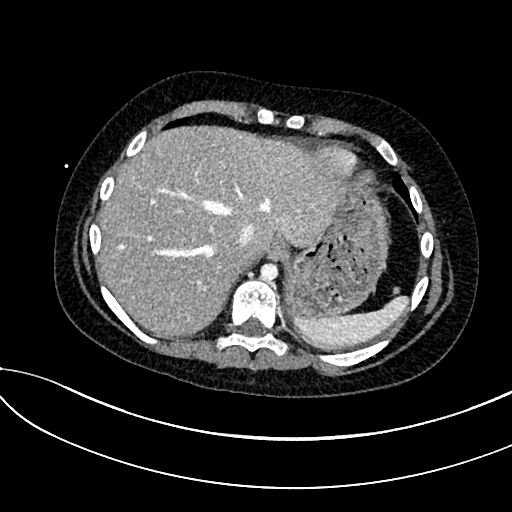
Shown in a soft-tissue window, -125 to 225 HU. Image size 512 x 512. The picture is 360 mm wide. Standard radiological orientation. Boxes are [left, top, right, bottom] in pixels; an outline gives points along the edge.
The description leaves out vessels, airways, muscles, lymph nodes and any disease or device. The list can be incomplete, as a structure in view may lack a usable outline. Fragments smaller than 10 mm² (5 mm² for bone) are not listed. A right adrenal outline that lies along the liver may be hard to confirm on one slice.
CT, axial slice, male aged 12, contrast given.
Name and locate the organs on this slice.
Spinal canal at [242, 318, 263, 336]. Left lung: outline 394,174 397,174 405,185 409,194 409,203 407,203 394,189 392,184 392,178. The heart is at [310, 145, 378, 185]. The esophagus is at [268, 246, 284, 261]. Liver: outline 184,126 225,127 294,144 341,186 341,193 310,243 297,247 276,230 264,250 233,281 217,316 198,331 171,335 141,325 108,287 100,257 100,214 120,172 146,143 157,134. Spleen at outline 400,296 407,296 409,299 401,314 379,334 355,345 333,346 313,341 301,334 293,324 294,317 315,319 376,311; [393, 286, 400, 293]. Stomach at outline 345,186 372,187 379,196 389,233 388,253 381,276 369,296 353,309 321,317 292,315 284,294 286,259 292,252 305,250 319,236 338,206. Bones: [89, 225, 100, 252]; [100, 178, 113, 199]; outline 102,287 104,287 112,295 132,323 143,334 155,341 153,343 141,339 117,316 104,299 102,294; outline 142,132 145,133 143,145 133,155 128,155 127,149 129,145; outline 232,334 238,334 248,338 262,338 267,334 270,334 275,340 280,344 284,344 286,347 284,352 279,355 269,347 258,347 251,351 243,345 232,344 222,346 219,343 221,339 227,338; [233, 282, 275, 327]; [258, 110, 272, 122]; [288, 116, 303, 127]; outline 383,341 386,341 387,343 379,351 365,359 350,365 336,365 328,361 325,361 321,357 354,352; outline 382,141 385,142 393,152 396,159 395,163 391,163 388,161 378,150 377,147 381,144; [410, 187, 422, 211]; outline 425,277 427,278 427,285 425,291 415,307 412,308 411,300 415,287; [421, 233, 433, 256]. The skin surface is at outline 196,70 228,72 289,86 368,94 406,111 437,141 469,202 477,234 479,267 475,297 465,326 451,348 432,367 394,387 325,399 271,399 208,391 127,363 87,337 68,318 54,281 54,240 60,204 72,170 103,126 130,99 160,80.